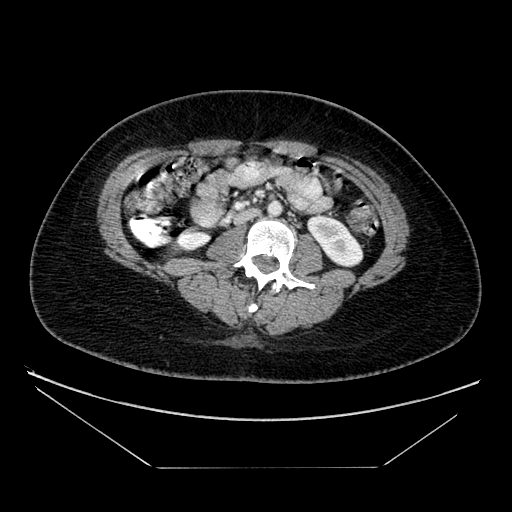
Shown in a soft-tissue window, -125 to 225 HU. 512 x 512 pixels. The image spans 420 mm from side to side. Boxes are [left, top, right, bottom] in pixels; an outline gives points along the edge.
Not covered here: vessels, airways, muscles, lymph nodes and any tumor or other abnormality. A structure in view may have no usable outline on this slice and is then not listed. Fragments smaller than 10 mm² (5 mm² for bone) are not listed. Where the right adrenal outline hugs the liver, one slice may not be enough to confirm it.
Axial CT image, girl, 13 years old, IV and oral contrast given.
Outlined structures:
- Large bowel: outline 179,156 223,159 208,169 192,187 189,195 176,204 174,211 177,222 170,244 161,248 148,247 140,243 129,230 122,211 122,202 140,171; [244, 154, 257, 159]; outline 298,156 305,156 317,163 320,167 319,172 317,174 314,174 296,168 292,162 292,159; outline 360,198 367,199 372,204 379,218 379,229 371,237 367,238 358,235 346,221 346,213 348,208 355,200
- Right kidney: outline 183,231 206,233 210,236 210,238 205,243 193,249 186,250 183,249 177,242 179,234
- Small bowel: outline 227,156 234,156 243,161 266,159 274,165 288,166 315,176 321,183 323,195 330,197 333,204 319,213 302,213 290,204 275,179 270,178 247,189 230,186 225,202 227,210 211,228 201,227 189,214 196,186 213,171 219,168 226,170
- Duodenum: outline 230,209 234,210 236,213 231,221 226,226 218,226 217,223
- Left kidney: outline 315,216 332,218 345,227 361,249 362,258 358,263 349,266 341,265 335,262 325,252 307,225 308,220
- Bone: outline 264,220 278,221 291,231 294,237 294,247 288,262 288,269 295,278 313,284 312,288 302,285 289,288 283,283 277,291 273,287 276,282 274,278 268,280 260,289 257,279 252,275 248,277 245,274 243,265 235,265 241,259 241,256 246,254 247,237 251,228 259,221 with a hole 261,253 269,256 273,254 279,260 279,268 268,274 262,273 250,259 253,255; [249, 304, 257, 311]
- Body surface (skin): outline 209,90 280,90 305,94 352,110 391,135 440,186 471,237 481,277 481,300 467,333 445,351 409,367 366,379 322,385 159,377 102,361 68,347 51,335 38,319 32,304 30,259 40,225 62,183 92,143 122,119 164,100